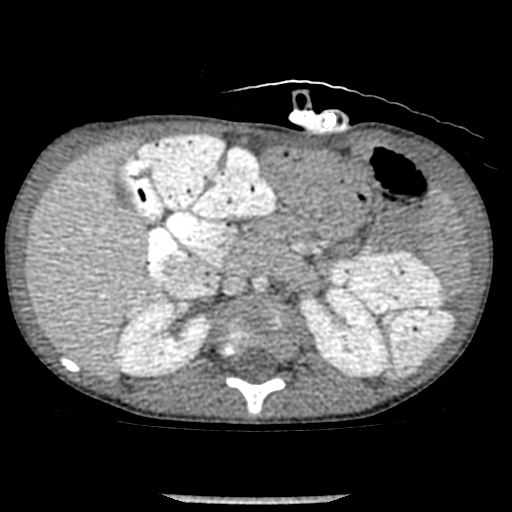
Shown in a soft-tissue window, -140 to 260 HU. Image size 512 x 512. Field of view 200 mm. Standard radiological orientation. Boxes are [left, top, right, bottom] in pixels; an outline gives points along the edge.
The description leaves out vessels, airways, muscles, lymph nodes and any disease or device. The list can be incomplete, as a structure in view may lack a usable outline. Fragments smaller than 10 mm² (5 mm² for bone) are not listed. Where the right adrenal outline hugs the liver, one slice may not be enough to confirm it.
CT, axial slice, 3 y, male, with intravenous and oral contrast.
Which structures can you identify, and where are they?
| Structure | Location |
|---|---|
| Liver | outline 121,139 141,141 111,172 110,193 116,205 136,218 143,227 143,283 130,302 116,336 113,360 119,377 110,382 62,355 44,335 32,311 25,286 24,254 32,212 52,179 81,152 |
| Gallbladder | [113, 179, 133, 211] |
| Right kidney | outline 172,300 187,302 189,307 165,331 177,339 184,323 202,314 209,324 209,333 204,343 187,363 171,372 149,377 126,374 119,367 115,356 117,341 123,328 142,309 |
| Large intestine | outline 187,133 214,134 249,152 272,190 277,208 269,215 235,222 238,233 225,254 221,278 214,294 195,299 163,299 129,315 130,306 146,281 147,229 122,177 123,164 133,151 149,140; outline 372,248 404,250 418,256 436,276 442,290 442,301 454,315 454,327 446,342 401,383 394,383 386,376 392,365 390,348 371,310 355,293 335,284 328,275 334,261 |
| Duodenum | outline 240,239 260,242 307,262 316,270 320,286 312,291 302,291 291,288 263,273 257,272 243,276 229,272 226,258 232,245 |
| Small intestine | outline 236,132 310,149 340,148 359,140 377,139 416,156 447,187 463,218 471,274 464,302 458,307 447,303 439,277 427,261 411,249 369,246 346,257 335,257 322,267 310,260 316,252 308,244 296,246 250,237 244,222 275,214 279,201 258,158 230,139 |
| Spinal canal | [235, 347, 276, 384] |
| Left kidney | outline 329,287 338,287 351,293 374,319 389,354 390,363 383,373 366,378 346,377 316,348 300,311 299,300 303,295 312,295 318,302 329,307 324,295 |
| Skeleton | [62, 358, 78, 371]; outline 232,377 240,379 249,384 255,385 262,384 275,378 279,378 284,383 284,386 281,389 270,391 263,398 260,410 257,413 252,413 248,409 248,402 244,395 236,387 231,387 227,384 226,380 |
| Outer skin contour | outline 305,106 392,124 437,142 462,163 481,196 493,245 489,291 471,340 439,378 403,403 364,419 303,425 222,425 161,421 121,411 74,389 39,360 18,329 1,283 1,272 4,273 1,225 31,165 54,138 87,122 140,114 181,113 274,122 |